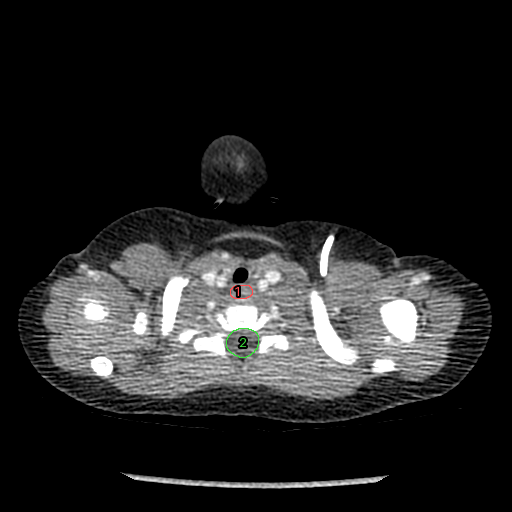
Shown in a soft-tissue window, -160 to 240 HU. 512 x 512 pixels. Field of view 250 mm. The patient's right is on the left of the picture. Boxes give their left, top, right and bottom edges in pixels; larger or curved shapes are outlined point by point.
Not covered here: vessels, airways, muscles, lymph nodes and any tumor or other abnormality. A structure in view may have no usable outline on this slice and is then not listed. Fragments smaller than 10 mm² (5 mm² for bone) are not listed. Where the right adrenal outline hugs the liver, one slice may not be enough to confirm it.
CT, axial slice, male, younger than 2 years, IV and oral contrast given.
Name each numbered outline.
1: esophagus
2: spinal canal
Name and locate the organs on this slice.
[{"structure": "spinal canal", "location": ["outline (238, 328) (251, 329) (255, 331) (258, 335) (257, 348) (254, 352) (246, 357) (239, 357) (234, 355) (226, 347) (226, 339) (228, 335) (233, 330)"]},
{"structure": "esophagus", "location": ["left=230, top=285, right=252, bottom=298"]},
{"structure": "skeleton", "location": ["left=84, top=300, right=107, bottom=320", "left=91, top=356, right=112, bottom=376", "left=133, top=312, right=146, bottom=334", "outline (175, 277) (187, 279) (187, 283) (181, 290) (180, 300) (178, 303) (178, 308) (175, 316) (175, 321) (173, 323) (173, 327) (166, 335) (164, 335) (161, 329) (161, 319) (163, 317) (163, 295) (166, 286) (170, 280)", "left=178, top=330, right=198, bottom=343", "outline (218, 333) (224, 334) (221, 337) (223, 340) (225, 352) (223, 355) (210, 354) (214, 353) (209, 350) (197, 350) (194, 347) (194, 341) (196, 339) (203, 337) (211, 337)", "outline (237, 305) (253, 306) (256, 308) (256, 316) (258, 318) (264, 313) (267, 316) (272, 316) (275, 312) (276, 313) (274, 317) (270, 317) (260, 328) (256, 330) (248, 328) (227, 330) (222, 327) (222, 325) (217, 319) (217, 315) (221, 314) (225, 318) (227, 316) (226, 310) (231, 306)", "left=259, top=335, right=288, bottom=353", "outline (313, 291) (317, 293) (325, 306) (329, 323) (343, 346) (355, 352) (356, 357) (351, 363) (342, 363) (335, 360) (325, 352) (319, 343) (314, 328) (314, 316) (310, 297)", "left=373, top=359, right=394, bottom=372", "outline (398, 299) (403, 299) (410, 302) (416, 312) (417, 318) (415, 326) (415, 335) (410, 342) (402, 341) (390, 332) (384, 324) (380, 312) (380, 308) (384, 304)", "left=384, top=336, right=392, bottom=343"]},
{"structure": "outer skin contour", "location": ["outline (224, 136) (248, 141) (259, 152) (265, 167) (261, 186) (244, 201) (225, 208) (224, 214) (259, 225) (293, 220) (342, 224) (364, 232) (398, 252) (439, 258) (482, 289) (491, 310) (489, 337) (476, 363) (458, 384) (436, 397) (366, 417) (328, 423) (291, 423) (239, 416) (174, 417) (115, 413) (81, 403) (42, 377) (24, 350) (18, 328) (20, 306) (28, 291) (63, 258) (83, 247) (122, 216) (151, 207) (217, 212) (219, 208) (202, 183) (201, 164) (207, 148)"]}]